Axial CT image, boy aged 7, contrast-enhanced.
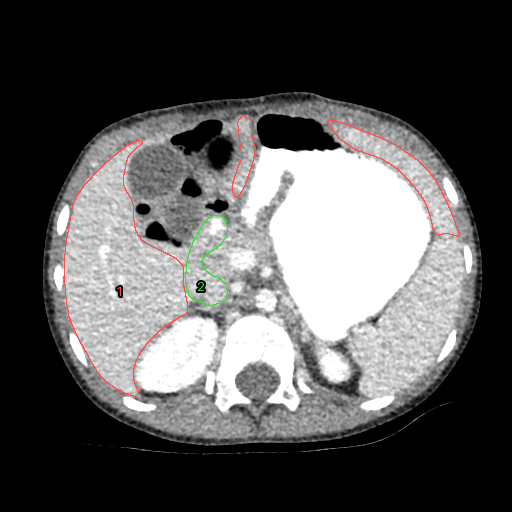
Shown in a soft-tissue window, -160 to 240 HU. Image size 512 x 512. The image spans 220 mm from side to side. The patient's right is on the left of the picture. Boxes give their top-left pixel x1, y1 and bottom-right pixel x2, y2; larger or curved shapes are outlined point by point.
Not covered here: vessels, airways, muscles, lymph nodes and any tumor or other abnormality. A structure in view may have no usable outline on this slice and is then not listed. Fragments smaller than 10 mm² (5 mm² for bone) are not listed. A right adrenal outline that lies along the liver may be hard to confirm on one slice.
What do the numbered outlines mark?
1: liver
2: duodenum
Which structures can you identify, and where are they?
- Liver: outline [136, 140, 142, 143, 128, 156, 123, 175, 124, 187, 133, 203, 134, 226, 142, 240, 182, 264, 187, 312, 161, 329, 140, 352, 133, 369, 138, 393, 133, 396, 116, 389, 99, 375, 74, 331, 66, 305, 64, 254, 76, 195, 107, 160]; outline [241, 116, 245, 116, 249, 118, 251, 121, 251, 135, 255, 151, 245, 185, 240, 194, 237, 197, 235, 197, 232, 192, 232, 182, 241, 159, 241, 150, 237, 126, 237, 121]; outline [328, 120, 342, 122, 383, 138, 417, 159, 439, 185, 455, 221, 458, 236, 448, 233, 436, 235, 426, 205, 410, 182, 389, 163, 355, 150, 339, 139, 328, 125]
- Gallbladder: outline [151, 143, 161, 143, 173, 148, 181, 158, 184, 168, 183, 174, 176, 189, 168, 195, 152, 199, 133, 197, 126, 185, 126, 168, 135, 151]
- Large intestine: outline [208, 118, 228, 119, 234, 125, 238, 158, 230, 181, 230, 192, 239, 204, 239, 214, 231, 224, 220, 213, 208, 213, 195, 229, 182, 261, 141, 235, 136, 224, 135, 203, 137, 200, 167, 198, 178, 190, 186, 165, 180, 151, 164, 138]
- Right kidney: outline [194, 315, 207, 316, 217, 324, 215, 353, 204, 374, 196, 383, 181, 391, 158, 393, 142, 390, 136, 382, 135, 369, 144, 350, 162, 331]
- Duodenum: x1=185 y1=215 x2=227 y2=305
- Pancreas: outline [234, 225, 239, 225, 248, 231, 258, 230, 265, 234, 269, 243, 269, 254, 265, 260, 259, 261, 257, 260, 257, 254, 249, 245, 238, 244, 230, 246, 226, 251, 226, 258, 237, 273, 230, 281, 226, 281, 218, 274, 210, 271, 204, 265, 204, 260, 225, 243, 230, 228]
- Spinal canal: x1=237 y1=363 x2=276 y2=398
- Stomach: outline [269, 110, 313, 116, 347, 148, 392, 168, 415, 191, 427, 216, 429, 240, 413, 273, 376, 315, 353, 325, 337, 343, 315, 336, 309, 330, 284, 283, 272, 251, 268, 223, 290, 187, 290, 172, 287, 170, 283, 174, 274, 199, 255, 227, 249, 228, 240, 220, 257, 152, 253, 122, 259, 114]
- Left adrenal gland: x1=301 y1=331 x2=310 y2=341
- Left kidney: x1=313 y1=341 x2=352 y2=384
- Spleen: outline [441, 236, 450, 236, 457, 242, 462, 259, 459, 301, 447, 335, 429, 368, 413, 385, 386, 395, 364, 395, 359, 389, 360, 369, 347, 348, 350, 334, 358, 326, 378, 321, 415, 274, 430, 245]
- Bones: x1=54 y1=267 x2=62 y2=287; x1=57 y1=208 x2=69 y2=232; x1=70 y1=335 x2=85 y2=361; x1=124 y1=397 x2=153 y2=411; outline [246, 316, 256, 316, 280, 326, 289, 338, 294, 351, 292, 384, 298, 397, 294, 408, 270, 400, 280, 383, 280, 376, 271, 365, 261, 360, 247, 363, 235, 376, 235, 385, 246, 402, 235, 403, 222, 410, 216, 403, 217, 389, 214, 387, 211, 391, 207, 390, 206, 376, 209, 372, 216, 372, 220, 366, 229, 329, 238, 319]; x1=298 y1=379 x2=308 y2=391; x1=363 y1=396 x2=391 y2=409; x1=440 y1=332 x2=455 y2=358; x1=444 y1=180 x2=457 y2=203; x1=464 y1=248 x2=471 y2=269
- Skin surface: outline [281, 93, 315, 94, 388, 113, 419, 131, 441, 154, 465, 193, 479, 239, 481, 294, 472, 332, 450, 372, 427, 399, 396, 419, 350, 437, 315, 443, 231, 446, 182, 444, 155, 437, 119, 421, 96, 405, 75, 381, 58, 350, 46, 314, 42, 279, 44, 243, 54, 202, 84, 147, 114, 122, 170, 106]